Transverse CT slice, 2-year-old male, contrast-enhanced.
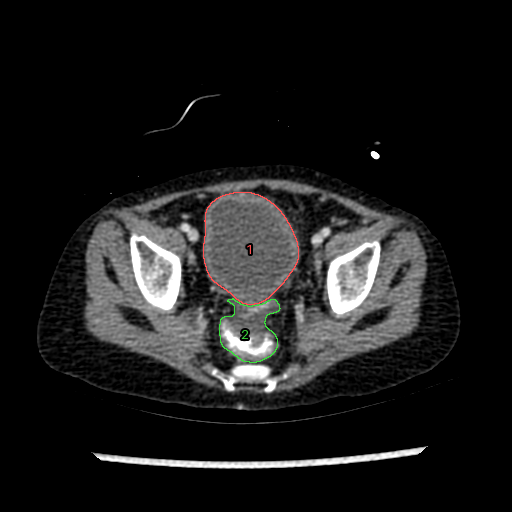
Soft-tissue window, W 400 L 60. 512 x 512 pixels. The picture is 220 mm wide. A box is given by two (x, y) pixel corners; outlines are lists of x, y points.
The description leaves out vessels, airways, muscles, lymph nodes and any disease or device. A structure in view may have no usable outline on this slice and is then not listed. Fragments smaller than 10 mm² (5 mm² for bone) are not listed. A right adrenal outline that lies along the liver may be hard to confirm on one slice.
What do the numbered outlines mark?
1: urinary bladder
2: rectum
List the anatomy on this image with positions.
Urinary bladder: outline (233, 192) (251, 192) (273, 203) (286, 218) (297, 241) (298, 259) (294, 268) (284, 282) (259, 303) (246, 304) (236, 299) (211, 279) (204, 263) (206, 209) (216, 198); about 15.4 cm² on this slice. The rectum is at outline (232, 298) (248, 306) (261, 304) (270, 299) (275, 299) (279, 304) (279, 310) (268, 314) (264, 322) (277, 338) (277, 347) (270, 356) (256, 362) (243, 361) (222, 346) (219, 335) (220, 319) (234, 313) (234, 306) (227, 301); about 5.2 cm² on this slice. The skeleton is at outline (133, 235) (138, 237) (145, 236) (179, 259) (180, 283) (178, 294) (173, 305) (167, 310) (150, 303) (136, 281) (130, 247); outline (246, 365) (263, 366) (267, 368) (269, 371) (267, 375) (269, 378) (279, 376) (282, 376) (283, 378) (277, 382) (273, 391) (265, 391) (265, 388) (268, 386) (268, 384) (262, 379) (250, 381) (234, 380) (230, 384) (233, 388) (227, 389) (224, 383) (213, 374) (216, 370) (219, 373) (223, 374) (227, 380) (229, 380) (233, 378) (233, 371) (238, 366); outline (375, 241) (379, 245) (379, 260) (369, 291) (353, 309) (337, 314) (332, 309) (327, 291) (327, 276) (330, 264) (337, 257) (350, 252) (362, 244). Outer skin contour: outline (260, 164) (289, 164) (324, 172) (409, 212) (432, 232) (447, 258) (460, 311) (455, 342) (436, 366) (409, 381) (372, 395) (276, 411) (240, 412) (191, 408) (111, 393) (69, 377) (47, 363) (37, 340) (42, 303) (64, 247) (91, 214) (118, 196) (178, 176) (211, 168).